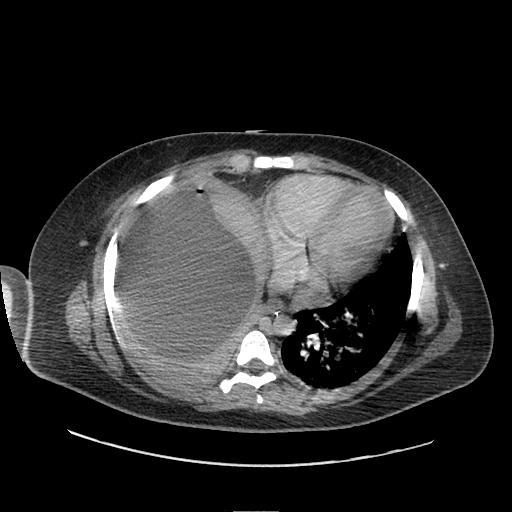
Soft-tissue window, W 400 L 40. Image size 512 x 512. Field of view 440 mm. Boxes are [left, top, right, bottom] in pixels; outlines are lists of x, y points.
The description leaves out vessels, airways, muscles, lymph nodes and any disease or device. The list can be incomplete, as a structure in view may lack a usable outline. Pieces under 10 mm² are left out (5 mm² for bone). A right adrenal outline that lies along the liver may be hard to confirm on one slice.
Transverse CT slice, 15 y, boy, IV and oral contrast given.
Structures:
Vertebral canal: [246, 358, 263, 373]. The left lung is at outline 403,234 411,254 411,283 404,325 377,363 348,384 331,388 309,384 287,369 281,349 283,341 296,330 298,321 295,315 302,310 325,308 347,295 377,268 with a hole 346,310 353,316 349,323 342,317 with a hole 314,332 329,344 326,347 322,345 318,351 311,349 310,355 304,359 299,354 301,343. Heart at outline 290,173 322,174 374,188 392,207 395,219 385,245 360,276 335,286 329,281 325,291 298,284 288,293 275,297 267,292 274,258 264,195 271,184. Esophagus at [268, 303, 284, 316]. The liver is at outline 182,186 208,188 248,204 259,217 269,253 267,276 229,364 215,381 194,391 162,385 134,360 122,337 116,306 118,261 128,229 157,195. Bone: outline 115,233 116,235 114,243 116,246 117,254 114,269 113,294 115,297 116,308 113,308 111,312 113,316 111,318 113,320 113,324 110,318 110,314 106,305 103,292 103,266 106,251; outline 169,176 171,176 171,180 162,190 148,200 136,203 136,201 148,186 162,178; outline 239,372 243,372 249,376 261,376 267,372 271,372 275,375 275,378 262,384 257,388 248,383 237,382 234,383 225,393 220,386 221,383 224,380 230,380; [237, 330, 274, 365]; [254, 157, 293, 167]; [257, 396, 262, 402]; outline 386,191 391,192 402,203 407,213 407,219 403,219 399,216 386,198; outline 418,255 424,273 424,281 427,283 422,286 425,290 422,294 421,292 420,293 421,297 418,300 419,308 409,309 412,287 412,273 414,263. The body surface (skin) is at outline 247,130 327,134 365,142 398,157 432,186 465,242 491,311 493,345 485,367 474,380 395,415 348,429 232,433 179,427 134,417 47,381 28,368 8,320 1,293 0,269 1,266 17,269 27,266 38,234 70,190 105,161 140,144 196,132.